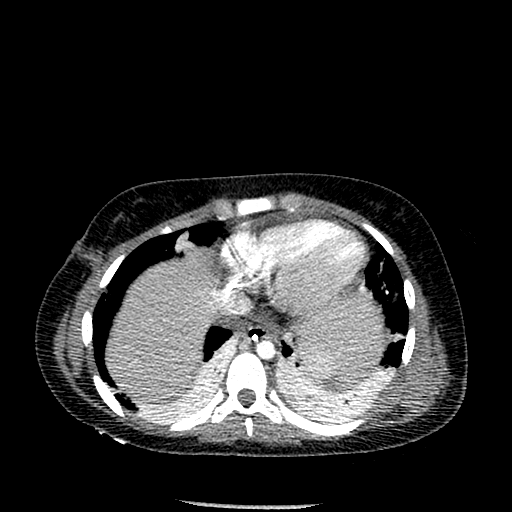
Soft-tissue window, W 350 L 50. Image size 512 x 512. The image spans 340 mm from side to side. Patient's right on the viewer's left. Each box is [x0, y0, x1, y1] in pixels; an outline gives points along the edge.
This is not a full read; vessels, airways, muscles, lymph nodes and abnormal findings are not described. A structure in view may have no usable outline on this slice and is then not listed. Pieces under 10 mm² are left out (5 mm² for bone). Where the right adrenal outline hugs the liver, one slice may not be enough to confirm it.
Axial CT image, girl aged 10, IV contrast given.
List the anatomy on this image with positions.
Right breast: outline 176,179 199,180 203,185 200,199 183,211 104,251 90,254 83,249 88,227 112,198 135,186
Right lung: outline 173,233 177,234 173,245 173,253 145,267 130,281 123,292 119,305 111,319 103,348 103,364 109,378 106,380 100,374 94,355 92,320 96,305 102,295 108,292 109,284 114,275 130,253 152,238; outline 214,222 220,223 221,229 210,244 206,245 202,243 196,243 190,238 190,229 193,226 196,226 198,224 207,224; outline 213,327 223,328 229,332 229,335 217,348 211,351 210,355 207,355 205,351 206,337 210,329
Liver: outline 199,249 214,252 219,300 217,314 201,347 199,372 189,391 178,399 158,404 139,403 115,385 106,365 106,345 115,316 126,291 143,271 158,262; outline 355,291 372,297 381,311 382,347 376,362 362,378 351,385 341,386 336,382 337,359 326,352 304,350 298,344 293,330 295,326 311,320
Heart: outline 283,212 323,214 349,224 365,239 368,255 358,279 319,311 293,323 265,325 239,313 226,301 219,283 218,253 226,235 237,225 259,216
Spinal canal: outline 243,389 250,389 254,392 255,401 253,403 245,405 238,401 238,393
Esophagus: outline 254,325 265,328 267,331 267,335 265,339 258,345 248,346 244,343 242,335 247,328
Spleen: outline 307,355 327,355 333,358 333,368 326,379 317,380 308,374 302,363 302,358
Left breast: outline 323,175 370,182 405,198 420,211 429,224 437,242 434,253 422,257 409,252 361,212 318,193 314,189 314,181
Left lung: outline 378,246 380,246 389,255 401,278 401,288 394,288 390,290 382,278 385,259 383,258 379,262 379,268 375,273 375,276 380,281 379,289 388,297 386,300 390,303 393,304 401,298 404,300 407,307 407,329 405,332 394,330 388,325 386,321 387,315 382,302 374,294 372,288 366,284 366,268 376,255 376,249
Skeleton: outline 86,312 91,317 92,328 91,338 87,343 83,341 81,334 82,318; outline 95,376 97,376 112,392 113,396 120,406 122,415 116,413 104,401 96,388 94,382; outline 120,256 123,257 113,275 105,285 101,286 100,282 106,270; outline 245,354 254,356 261,364 265,378 264,396 273,406 278,409 284,408 325,426 352,421 360,421 359,423 344,434 321,435 298,427 283,416 281,422 278,423 259,411 249,413 246,410 233,409 218,422 209,417 189,429 173,429 172,426 176,420 189,417 210,405 218,390 221,390 223,397 214,406 215,409 228,398 226,380 231,366 238,357 with a hole 244,387 252,389 256,395 255,401 248,410 245,410 237,400 237,393; outline 261,198 264,198 269,202 270,206 267,209 262,209 244,214 241,214 239,212 238,206 242,201 258,200; [245, 418, 253, 435]; outline 365,224 371,226 387,240 392,249 391,253 387,251 364,227; outline 412,328 414,331 415,339 409,358 407,361 405,361 403,358 404,347 406,339 410,333 409,330; outline 406,281 408,281 411,284 414,291 415,301 412,307 410,307 407,304 404,296 404,283
Outer skin contour: outline 284,172 331,174 372,182 403,196 426,219 453,279 465,328 467,381 463,400 453,417 438,430 413,443 384,451 252,458 155,453 115,441 70,414 48,387 38,365 36,319 50,282 97,212 124,190 148,182